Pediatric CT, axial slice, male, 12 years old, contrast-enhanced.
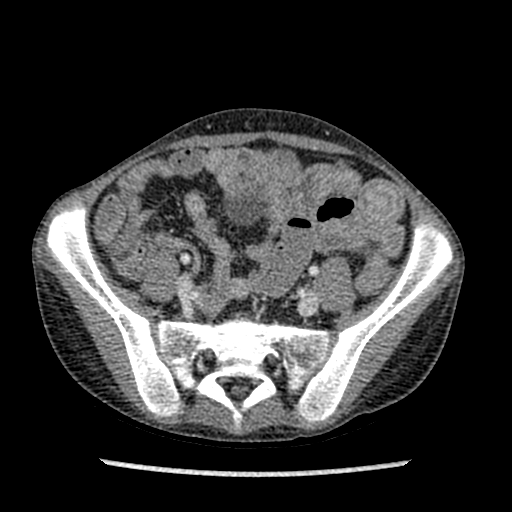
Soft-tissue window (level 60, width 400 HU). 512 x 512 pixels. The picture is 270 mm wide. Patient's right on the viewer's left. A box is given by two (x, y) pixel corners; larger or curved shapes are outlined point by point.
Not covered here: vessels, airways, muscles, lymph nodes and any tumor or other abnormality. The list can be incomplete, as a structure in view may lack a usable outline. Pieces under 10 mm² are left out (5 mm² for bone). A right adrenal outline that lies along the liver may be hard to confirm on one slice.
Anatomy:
Small intestine: outline (229, 147) (277, 149) (290, 152) (304, 162) (338, 160) (364, 179) (393, 181) (405, 198) (405, 208) (399, 220) (404, 228) (400, 254) (392, 257) (373, 242) (364, 243) (358, 250) (314, 249) (308, 263) (283, 295) (255, 293) (245, 298) (235, 297) (212, 320) (202, 316) (195, 306) (199, 291) (190, 274) (193, 254) (189, 250) (154, 245) (147, 253) (140, 279) (134, 280) (117, 272) (96, 242) (94, 219) (100, 201) (116, 191) (119, 178) (136, 164) (153, 157) (166, 157) (187, 148) (207, 151)
Large intestine: (354, 245)-(393, 294)
Urinary bladder: (224, 184)-(267, 226)
Bones: outline (76, 208) (85, 211) (87, 242) (100, 275) (125, 306) (149, 323) (156, 355) (168, 369) (179, 395) (176, 409) (168, 415) (148, 408) (138, 390) (122, 334) (114, 319) (66, 270) (48, 245) (49, 228) (54, 218); outline (422, 225) (446, 239) (451, 259) (421, 293) (366, 342) (334, 410) (323, 419) (308, 419) (299, 410) (308, 384) (323, 368) (322, 365) (302, 385) (292, 387) (286, 369) (278, 368) (272, 355) (267, 353) (256, 365) (270, 379) (275, 391) (246, 408) (244, 401) (264, 381) (237, 373) (216, 377) (215, 382) (241, 416) (236, 422) (230, 408) (201, 393) (197, 387) (206, 376) (222, 367) (234, 365) (238, 359) (232, 357) (222, 361) (210, 347) (203, 349) (190, 366) (193, 383) (186, 386) (163, 353) (158, 327) (162, 321) (212, 327) (245, 321) (323, 331) (333, 348) (342, 331) (369, 316) (395, 287) (410, 257) (415, 230)
Skin surface: outline (234, 108) (299, 112) (324, 120) (356, 137) (391, 163) (440, 210) (456, 233) (463, 251) (463, 277) (453, 319) (441, 353) (428, 375) (410, 394) (393, 405) (323, 435) (276, 443) (227, 443) (175, 435) (138, 423) (101, 403) (71, 377) (54, 352) (42, 322) (32, 266) (32, 244) (38, 225) (51, 204) (65, 192) (91, 180) (173, 129) (206, 114)